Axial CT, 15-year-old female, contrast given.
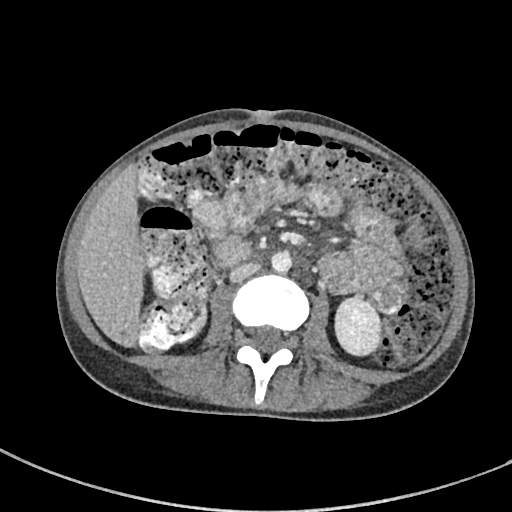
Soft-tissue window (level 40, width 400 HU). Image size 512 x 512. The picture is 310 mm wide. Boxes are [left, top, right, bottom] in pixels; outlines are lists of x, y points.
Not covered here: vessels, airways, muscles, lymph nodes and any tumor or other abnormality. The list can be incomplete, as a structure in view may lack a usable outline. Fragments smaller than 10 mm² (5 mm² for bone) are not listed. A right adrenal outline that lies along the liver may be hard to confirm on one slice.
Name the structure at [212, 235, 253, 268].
Duodenum.
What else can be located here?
- Liver: outline 131,165 136,169 134,213 141,283 136,318 137,342 133,347 126,347 108,336 89,311 80,290 77,255 95,203 108,184
- Small intestine: outline 284,175 301,176 330,186 348,202 374,208 396,220 394,235 409,264 402,300 396,308 381,312 368,295 333,295 324,283 318,269 321,257 328,252 347,252 351,238 356,236 344,212 322,217 300,202 276,204 247,233 228,233 210,242 193,214 201,201 222,199 235,186 265,182
- Large intestine: outline 252,123 298,128 379,158 402,171 434,208 449,238 454,292 441,335 417,363 386,370 378,367 373,359 382,348 384,319 403,303 411,272 410,262 396,232 400,227 398,220 377,207 349,200 327,183 296,173 236,184 221,197 206,197 191,208 220,279 209,293 206,324 198,335 185,343 157,352 148,352 139,346 140,318 152,299 153,285 140,249 138,217 151,202 136,195 139,181 137,158 151,148 176,138 217,128 239,129
- Left kidney: [335, 298, 380, 356]
- Bones: outline 269,275 280,276 292,281 307,299 307,316 295,329 285,330 270,324 245,325 233,311 233,303 238,291 254,278; outline 243,346 249,346 253,348 259,354 260,359 263,363 266,363 277,351 283,348 289,350 292,354 292,358 287,364 280,364 275,368 266,385 263,399 259,403 256,403 255,398 256,386 253,370 249,364 243,363 237,358 237,353
- Skin surface: outline 227,108 303,110 343,122 407,160 445,198 467,241 473,265 475,300 463,354 447,379 427,397 395,413 346,421 196,413 151,407 120,397 99,385 77,363 64,338 56,301 58,253 74,209 100,175 133,147 182,120